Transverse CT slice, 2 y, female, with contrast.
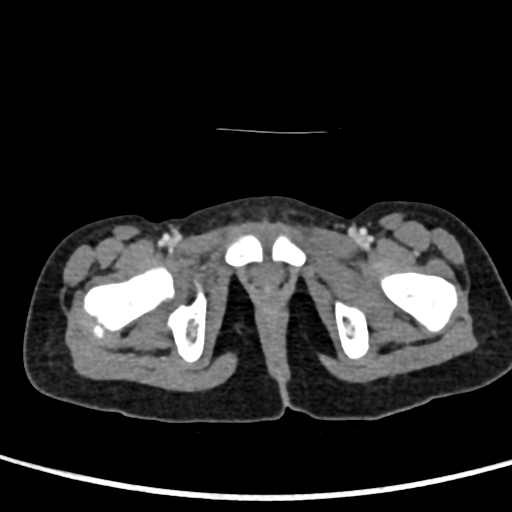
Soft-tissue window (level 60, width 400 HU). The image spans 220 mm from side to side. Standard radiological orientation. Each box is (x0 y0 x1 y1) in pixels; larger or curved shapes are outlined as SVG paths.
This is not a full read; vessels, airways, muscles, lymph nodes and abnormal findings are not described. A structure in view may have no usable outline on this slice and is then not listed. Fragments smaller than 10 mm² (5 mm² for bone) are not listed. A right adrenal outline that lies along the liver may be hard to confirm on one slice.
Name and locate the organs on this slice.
| Label | Position |
|---|---|
| Right proximal femur | outline M156 266H163L171 273L175 285L174 298L156 306L123 328L108 331L102 340L96 338L93 333L96 318L84 308L87 292L94 286L122 282Z |
| Urinary bladder | (257 262 279 273) |
| Rectum | (266 306 274 314) |
| Left proximal femur | outline M394 273L434 275L447 280L452 285L456 295V305L444 327L431 329L425 326L385 295L381 289V281L385 276Z |
| Other bones | (168 292 206 362); (226 235 262 266); (272 236 305 266); (335 302 368 358) |
| Outer skin contour | outline M255 196L289 197L343 214L385 201H414L437 206L457 217L479 239L510 286V374L474 391L377 420L332 422L289 414L254 424L167 423L137 419L60 401L46 395L32 383L23 360L26 317L40 272L63 239L78 228L104 218L134 215L168 219Z |